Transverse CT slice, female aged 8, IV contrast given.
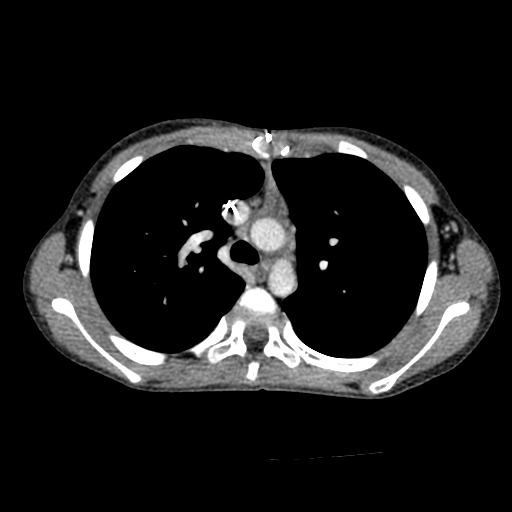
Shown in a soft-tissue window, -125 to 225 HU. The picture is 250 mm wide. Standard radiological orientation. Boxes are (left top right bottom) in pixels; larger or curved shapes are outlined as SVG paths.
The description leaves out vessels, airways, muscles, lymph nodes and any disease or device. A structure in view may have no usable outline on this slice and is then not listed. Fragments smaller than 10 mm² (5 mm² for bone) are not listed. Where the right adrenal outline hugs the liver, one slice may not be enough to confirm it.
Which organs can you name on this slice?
Spinal canal, right lung, left lung and esophagus.
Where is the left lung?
Outline M324 154L356 156L384 174L408 201L425 236V270L415 305L386 343L357 357L328 355L306 344L282 306L300 284L298 228L272 165L277 160H309Z with a hole M321 259L329 262L324 272L317 267Z; about 54.5 cm² on this slice.
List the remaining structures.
- Spinal canal: (244 324 265 342)
- Right lung: outline M179 146L243 154L259 165L263 179L251 195L231 197L219 208L229 234L215 251V257L242 280L241 292L203 338L184 349L170 352L145 347L114 325L94 290L90 262L96 225L114 187L147 160Z with a hole M207 227L216 233L214 237L202 245L199 254H191L189 265L179 270L175 266L176 251L191 233Z; about 56.0 cm² on this slice
- Esophagus: (247 261 267 283)
- Skeleton: outline M56 298L66 299L72 305L78 321L91 339L117 362L137 374L139 376V380L134 382L132 381L86 338L79 327L69 316L56 311L51 304L52 301Z; (78 222 93 273); outline M113 337L123 339L136 346L159 354L161 357V361L158 364L154 365L138 363L125 355L115 345L112 340Z; (114 157 141 180); outline M222 318L225 319L227 329L223 337L217 343L218 344L225 341L231 335L232 326L236 322L241 321L244 324L242 339L246 348L243 354L241 355L233 353L215 362H212L208 357V353L209 350L215 345L214 344L205 347L198 354L195 348L215 330Z; (240 288 275 310); (247 363 258 379); outline M287 322L297 338L316 352L333 358H367L374 362L371 366L363 370L342 372L313 365L300 356L298 363L295 366L290 367L278 357L267 355L264 351V348L269 341V329L271 327H274L278 331L280 340L289 349H293L287 342L283 333Z; (339 142 365 157); outline M459 302H465L469 306L468 310L463 314L454 316L444 326L429 348L401 373L388 389L383 390L379 393L372 391L370 389V386L374 382L381 380L400 370L420 352L436 332L446 309L452 304Z; (405 187 428 222); outline M432 263H434L436 267L435 283L427 305L421 312H418V301L424 277L427 269Z
- Outer skin contour: outline M178 118H211L275 129L358 128L387 138L412 152L434 172L495 261L500 296L497 311L485 335L460 363L447 372L407 391L378 399L280 391H143L68 359L44 337L28 310L23 292L28 259L84 175L109 147L140 128Z